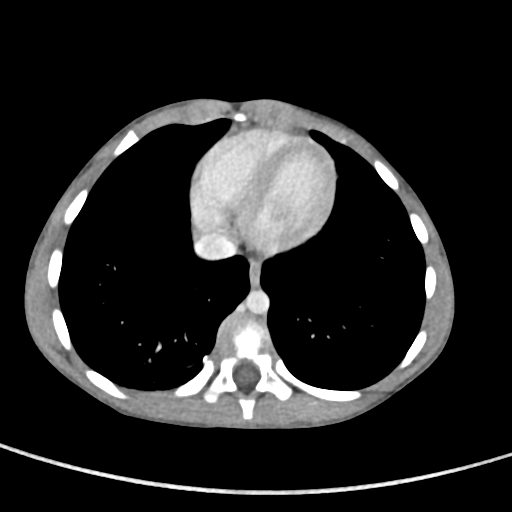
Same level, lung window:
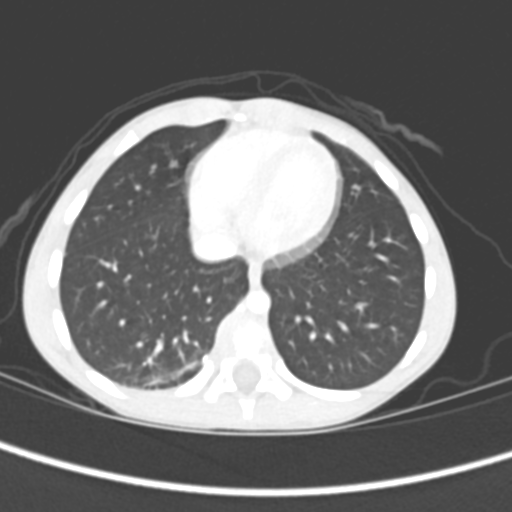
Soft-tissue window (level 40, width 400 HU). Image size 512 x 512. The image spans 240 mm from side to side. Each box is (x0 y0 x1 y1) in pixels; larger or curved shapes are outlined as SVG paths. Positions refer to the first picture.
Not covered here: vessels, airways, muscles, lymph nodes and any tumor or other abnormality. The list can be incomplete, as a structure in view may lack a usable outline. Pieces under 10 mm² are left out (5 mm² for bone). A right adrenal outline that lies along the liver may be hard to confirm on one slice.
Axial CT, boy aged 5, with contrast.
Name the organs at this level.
Right lung, heart, spinal canal, esophagus and left lung.
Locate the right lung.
Outline M217 120L227 122L224 131L199 152L187 168V231L191 251L198 260L208 263L231 258L244 260L249 287L218 323L211 348L199 361L186 363L176 372L179 376L199 365L193 376L169 387H153L162 381L160 377L152 378L146 384L149 387L119 383L86 362L70 335L60 301V276L68 236L96 183L126 151L161 128L202 126Z with a hole M158 339L163 341L164 347L150 366H144L143 362Z.
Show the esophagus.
At (250 261 260 284).
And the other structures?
- Heart: outline M258 128L308 136L326 151L334 166L333 200L323 223L305 240L270 256L223 232H199L191 209L192 179L206 153L228 136Z
- Spinal canal: outline M242 362H250L260 372V378L255 386L247 393L240 391L232 379L233 370L237 365Z
- Left lung: outline M314 133L348 148L370 166L397 197L423 254V310L413 340L403 356L382 377L354 389L319 387L297 377L278 352L268 324L272 300L262 285L264 269L269 266L279 268L310 253L328 233L340 203L342 176L338 164L326 146L314 138Z
- Bones: (48 250 61 286); (53 310 69 348); (64 190 86 223); (86 371 124 397); (115 131 137 154); outline M204 357L211 361L213 365V370L205 383L197 392L193 394L183 396L177 395L176 391L180 387L192 380L204 368Z; outline M230 358L236 359L232 366L231 372L232 380L236 388L233 391H221L216 395V399L214 401H208L205 398V396L209 392L212 384L220 373L222 361Z; outline M248 324L255 325L263 331L257 353L259 355L267 354L270 357L272 371L290 389L291 393L284 400L280 399L271 391L257 390L256 386L262 376L259 366L252 359L247 357H238L237 355L238 349L234 338Z; (240 399 254 418); outline M279 360L282 362L285 368L294 378L304 384L325 390L357 392L359 395L351 400L345 401L327 400L315 396L279 374L276 370V363Z; (375 161 397 188); (402 332 425 366); (410 214 427 242); (425 267 435 297)
- Skin surface: outline M193 99L279 100L347 126L398 174L433 224L445 252L453 284V320L449 335L439 354L422 372L361 414L330 425L300 429L187 430L163 426L122 414L83 390L48 361L32 338L24 308L26 273L36 241L61 196L94 155L128 124L158 108Z